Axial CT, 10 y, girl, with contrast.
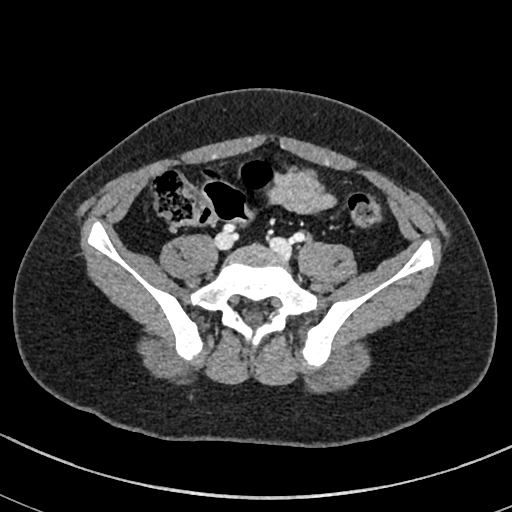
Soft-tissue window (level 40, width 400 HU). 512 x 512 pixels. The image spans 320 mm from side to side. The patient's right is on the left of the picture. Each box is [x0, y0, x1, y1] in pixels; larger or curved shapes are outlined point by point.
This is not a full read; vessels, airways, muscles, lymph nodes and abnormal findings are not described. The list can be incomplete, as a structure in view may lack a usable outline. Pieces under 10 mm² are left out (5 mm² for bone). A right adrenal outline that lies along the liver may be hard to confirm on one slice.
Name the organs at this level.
Large bowel and small bowel.
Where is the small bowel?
Outline 204,166 215,167 222,173 223,177 228,182 248,194 247,207 255,216 253,222 245,227 240,227 235,223 222,221 216,217 212,206 200,192 200,188 205,181 205,178 199,171; outline 294,164 306,166 318,172 319,181 338,200 333,208 317,213 299,214 289,211 280,205 268,203 265,190 275,173 277,171 285,174.
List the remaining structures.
- Large bowel: outline 167,168 177,169 209,204 213,211 213,219 208,225 201,227 185,225 179,227 174,233 170,231 168,224 154,210 148,184 153,175; [238, 158, 273, 190]; [346, 190, 381, 228]
- Bone: outline 96,222 101,224 117,254 152,287 173,296 185,314 195,324 202,345 201,349 190,359 186,359 178,353 173,330 157,300 132,273 88,242 92,226; outline 233,263 253,268 278,266 284,269 300,288 316,298 316,306 297,314 288,314 280,330 264,334 255,344 253,339 257,330 265,324 270,324 280,313 283,304 277,296 252,299 235,293 226,300 231,310 250,328 249,338 226,325 220,309 208,309 191,300 192,294 213,282 225,267; outline 427,240 432,250 433,263 394,280 361,303 344,320 334,334 330,351 325,361 318,366 308,363 303,354 308,332 321,322 330,308 336,302 361,297 386,282 410,260
- Body surface (skin): outline 245,88 308,92 363,110 391,128 419,154 456,199 481,246 497,308 495,345 489,366 481,380 461,399 389,435 336,447 166,441 112,427 59,400 29,373 14,335 14,284 30,242 58,197 89,166 155,116 200,96